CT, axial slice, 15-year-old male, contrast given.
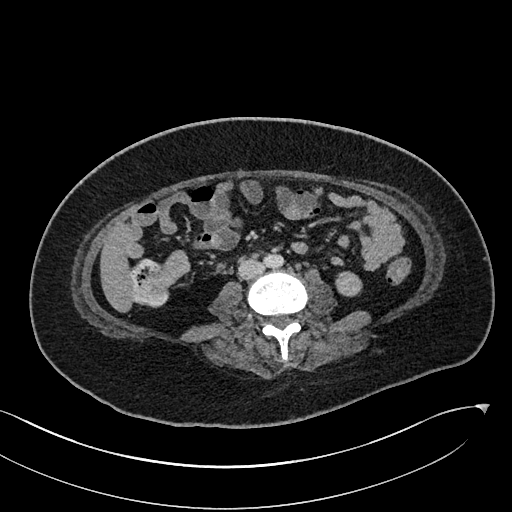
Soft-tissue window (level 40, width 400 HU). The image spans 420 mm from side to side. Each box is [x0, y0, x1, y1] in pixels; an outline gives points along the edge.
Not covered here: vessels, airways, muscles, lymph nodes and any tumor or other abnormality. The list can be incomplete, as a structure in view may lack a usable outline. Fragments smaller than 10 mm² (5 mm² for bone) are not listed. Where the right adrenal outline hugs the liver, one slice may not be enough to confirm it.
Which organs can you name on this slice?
Liver, small bowel, large bowel and left kidney.
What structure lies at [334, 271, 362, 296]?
Left kidney.
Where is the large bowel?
At [130, 258, 176, 307]; [311, 185, 323, 195]; [385, 256, 411, 285].
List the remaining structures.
Liver: [100, 224, 132, 312]
Small bowel: outline 245,178 257,179 261,183 263,196 258,204 252,205 237,186 230,190 231,214 234,217 239,215 243,220 239,241 233,249 190,248 194,237 203,231 204,222 179,201 168,210 169,217 177,226 176,231 172,234 163,233 156,219 151,225 141,228 143,236 138,241 144,246 143,255 136,259 127,257 123,222 133,208 198,184; [162, 248, 191, 279]; [216, 261, 226, 272]; [274, 185, 322, 220]; [290, 241, 307, 254]; outline 328,192 334,192 342,196 359,195 365,200 375,200 380,206 392,211 401,222 401,233 405,240 402,251 390,257 377,269 364,270 364,260 360,253 360,235 356,230 346,227 346,225 355,219 362,218 367,209 361,205 351,208 341,207 328,198; [330, 256, 345, 266]; [337, 234, 349, 249]
Bone: [248, 272, 307, 314]; outline 294,322 298,323 300,328 298,331 293,332 288,338 287,358 284,359 282,357 280,343 277,338 273,335 266,335 262,330 268,324 280,330 283,330 288,325
Body surface (skin): outline 238,116 297,118 369,134 419,157 456,190 477,224 493,273 493,317 487,336 475,355 454,367 384,389 327,413 283,425 247,429 176,427 133,417 79,389 50,364 34,335 29,291 38,246 61,201 92,169 131,144 185,124